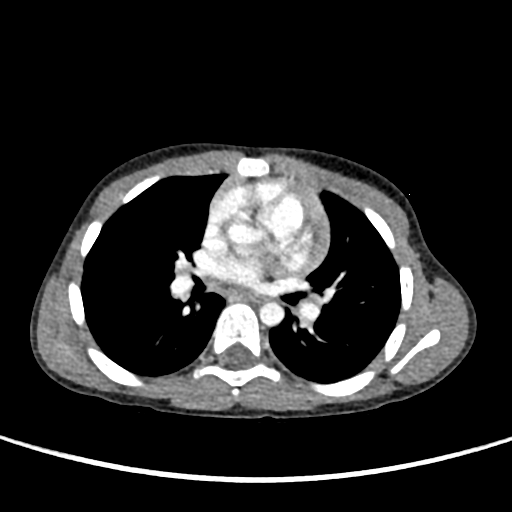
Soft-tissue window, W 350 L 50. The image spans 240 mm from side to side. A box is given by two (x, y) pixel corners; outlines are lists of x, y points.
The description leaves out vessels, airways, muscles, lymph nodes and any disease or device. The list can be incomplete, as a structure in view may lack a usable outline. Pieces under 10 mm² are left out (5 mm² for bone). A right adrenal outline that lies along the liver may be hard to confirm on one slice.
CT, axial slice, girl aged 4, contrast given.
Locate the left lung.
Outline (329, 194) (362, 214) (383, 241) (397, 269) (399, 307) (383, 344) (360, 369) (333, 381) (317, 381) (297, 373) (276, 354) (270, 333) (284, 327) (297, 337) (304, 348) (308, 345) (301, 332) (306, 332) (316, 342) (333, 346) (320, 336) (316, 324) (336, 293) (346, 287) (340, 283) (350, 270) (344, 267) (328, 284) (311, 276) (324, 263) (332, 245) (332, 221) (325, 202); area 26.1 cm².
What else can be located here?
Right lung: outline (201, 176) (220, 176) (221, 180) (207, 202) (205, 224) (197, 246) (188, 252) (181, 247) (173, 251) (176, 257) (172, 262) (173, 277) (167, 285) (167, 293) (179, 303) (179, 316) (190, 316) (192, 323) (202, 308) (201, 298) (205, 294) (216, 294) (223, 304) (218, 309) (205, 344) (188, 363) (166, 373) (139, 373) (115, 361) (102, 348) (88, 324) (82, 296) (86, 259) (107, 222) (143, 192) (169, 178) with a hole (165, 326) (166, 334) (159, 347) (156, 350) (152, 346) (144, 348); area 39.6 cm²
Heart: outline (253, 183) (278, 183) (294, 191) (307, 212) (313, 234) (312, 258) (307, 271) (297, 281) (274, 293) (263, 293) (213, 277) (206, 272) (202, 257) (213, 205) (233, 188); area 21.8 cm²
Thymus: (216, 173)-(244, 197); outline (303, 186) (310, 188) (318, 197) (323, 208) (328, 225) (328, 246) (324, 255) (316, 266) (314, 266) (314, 226) (310, 208) (301, 190); area 2.9 cm²
Vertebral canal: (226, 348)-(247, 367)
Esophagus: (227, 286)-(262, 304)
Bone: (68, 284)-(83, 323); (81, 222)-(100, 255); outline (90, 349) (94, 349) (103, 354) (111, 361) (130, 373) (140, 384) (127, 385) (114, 381) (108, 377) (95, 364) (91, 358) (88, 351); outline (156, 176) (158, 178) (153, 183) (134, 197) (126, 202) (123, 200) (126, 194) (139, 183) (146, 179); outline (260, 364) (277, 372) (279, 374) (279, 378) (275, 381) (269, 377) (258, 375) (241, 385) (231, 385) (212, 373) (205, 373) (197, 377) (194, 376) (194, 374) (197, 371) (208, 366) (216, 366) (223, 370) (239, 371) (248, 370); (214, 304)-(259, 355); (238, 158)-(267, 175); outline (366, 372) (373, 373) (371, 379) (363, 387) (347, 395) (326, 395) (318, 391) (315, 387) (317, 385) (334, 384); outline (367, 208) (376, 213) (385, 222) (393, 236) (393, 247) (390, 247) (388, 245) (382, 232) (367, 216) (365, 211); (385, 324)-(405, 360); outline (434, 329) (436, 329) (439, 332) (439, 339) (437, 342) (416, 352) (398, 371) (393, 373) (391, 371) (392, 368) (423, 337); (400, 267)-(413, 309)
Body surface (skin): outline (198, 142) (318, 150) (366, 166) (396, 186) (409, 202) (429, 248) (463, 288) (473, 307) (475, 334) (457, 366) (433, 386) (401, 401) (363, 415) (316, 421) (187, 419) (77, 393) (52, 379) (32, 350) (30, 320) (44, 276) (81, 205) (98, 182) (124, 162) (155, 149)